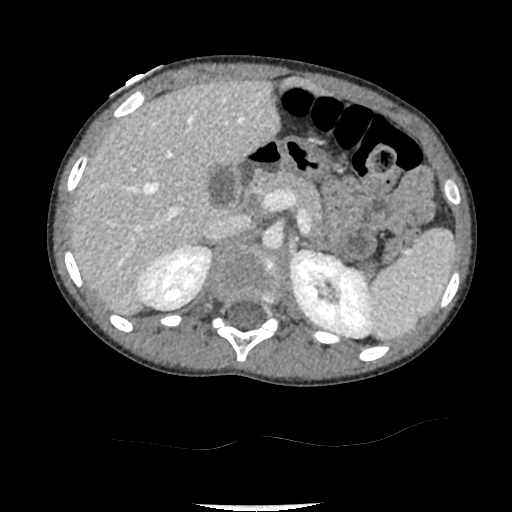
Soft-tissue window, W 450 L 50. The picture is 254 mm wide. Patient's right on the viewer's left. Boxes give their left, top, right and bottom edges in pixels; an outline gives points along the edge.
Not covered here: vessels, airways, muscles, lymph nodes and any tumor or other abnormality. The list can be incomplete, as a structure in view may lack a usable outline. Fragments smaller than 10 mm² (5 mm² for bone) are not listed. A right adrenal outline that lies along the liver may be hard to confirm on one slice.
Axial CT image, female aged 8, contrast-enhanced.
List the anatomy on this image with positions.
[{"structure": "liver", "location": ["outline (219, 80) (270, 81) (281, 129) (231, 163) (219, 163) (207, 169) (204, 198) (214, 215) (202, 226) (202, 240) (174, 245) (149, 260) (140, 269) (134, 285) (135, 298) (143, 309) (132, 315) (118, 315) (107, 308) (88, 286) (72, 245) (71, 216) (88, 163) (108, 133) (138, 107) (177, 88)", "outline (295, 75) (301, 76) (333, 93) (315, 93) (310, 89) (300, 85) (290, 85) (282, 91) (278, 90) (278, 84) (282, 80)"], "area": "about 65.9 cm² on this slice"},
{"structure": "right kidney", "location": ["outline (185, 245) (205, 246) (212, 254) (209, 270) (197, 294) (183, 306) (172, 310) (155, 309) (141, 302) (137, 294) (137, 284) (142, 270) (169, 250)"], "area": "about 8.9 cm² on this slice"},
{"structure": "gallbladder", "location": ["left=206, top=165, right=238, bottom=212"], "area": "about 3.2 cm² on this slice"},
{"structure": "spinal canal", "location": ["left=225, top=300, right=265, bottom=330"]},
{"structure": "duodenum", "location": ["outline (274, 138) (278, 138) (281, 142) (281, 152) (288, 170) (286, 172) (264, 177) (258, 181) (249, 196) (245, 208) (242, 211) (231, 215) (230, 211) (237, 201) (240, 187) (239, 172) (235, 163) (258, 146)"], "area": "about 4.8 cm² on this slice"},
{"structure": "pancreas", "location": ["outline (282, 174) (298, 176) (307, 180) (315, 187) (319, 197) (322, 214) (321, 222) (319, 224) (315, 225) (312, 223) (309, 211) (301, 203) (299, 198) (292, 191) (285, 188) (272, 189) (264, 195) (259, 204) (264, 212) (263, 214) (254, 215) (247, 211) (256, 187) (263, 180)", "left=358, top=260, right=379, bottom=282"], "area": "about 4.8 cm² on this slice"},
{"structure": "large intestine", "location": ["outline (291, 87) (303, 88) (319, 96) (342, 98) (380, 112) (418, 142) (423, 151) (422, 162) (404, 173) (392, 191) (383, 194) (368, 191) (352, 171) (347, 149) (341, 149) (328, 132) (316, 129) (306, 115) (294, 116) (284, 110) (280, 97)", "outline (411, 228) (420, 229) (421, 231) (417, 238) (394, 260) (386, 264) (383, 264) (382, 255) (386, 240) (389, 237) (398, 237) (406, 230)"], "area": "about 19.2 cm² on this slice"},
{"structure": "stomach", "location": ["left=282, top=136, right=328, bottom=179"], "area": "about 3.5 cm² on this slice"},
{"structure": "left kidney", "location": ["outline (301, 249) (331, 254) (347, 267) (354, 267) (361, 272) (372, 302) (372, 329) (367, 336) (352, 338) (327, 330) (313, 322) (298, 306) (292, 291) (289, 264) (293, 255)"], "area": "about 13.5 cm² on this slice"},
{"structure": "small intestine", "location": ["outline (423, 164) (432, 168) (436, 178) (436, 210) (429, 222) (408, 226) (397, 234) (388, 229) (379, 230) (374, 253) (359, 260) (343, 261) (336, 254) (311, 244) (311, 229) (324, 222) (319, 193) (323, 178) (330, 174) (342, 177) (349, 173) (366, 193) (386, 196) (397, 188) (405, 174)"], "area": "about 18.1 cm² on this slice"},
{"structure": "spleen", "location": ["outline (435, 227) (449, 229) (455, 242) (451, 270) (439, 299) (428, 313) (419, 318) (413, 329) (390, 340) (374, 338) (371, 283) (383, 268) (403, 255) (426, 230)"], "area": "about 14.8 cm² on this slice"},
{"structure": "skeleton", "location": ["left=65, top=252, right=82, bottom=286", "left=67, top=157, right=86, bottom=190", "left=110, top=315, right=132, bottom=331", "left=114, top=92, right=143, bottom=117", "left=161, top=315, right=180, bottom=326", "outline (217, 318) (219, 318) (225, 325) (235, 328) (243, 333) (260, 328) (264, 323) (270, 319) (274, 319) (277, 324) (272, 335) (258, 342) (248, 351) (245, 356) (245, 359) (243, 361) (239, 361) (237, 358) (236, 351) (232, 345) (226, 338) (221, 336) (217, 331) (218, 329) (214, 327) (213, 321)", "left=314, top=331, right=338, bottom=343", "left=359, top=346, right=388, bottom=361", "left=441, top=273, right=458, bottom=306", "left=445, top=180, right=459, bottom=203"]},
{"structure": "outer skin contour", "location": ["outline (227, 54) (302, 61) (371, 82) (420, 111) (437, 128) (453, 152) (468, 182) (475, 209) (477, 238) (473, 274) (465, 298) (450, 323) (425, 350) (405, 364) (356, 381) (308, 386) (281, 385) (235, 375) (166, 373) (142, 365) (105, 343) (84, 324) (62, 295) (48, 257) (48, 209) (58, 169) (79, 130) (114, 91) (133, 77) (179, 60)"]}]